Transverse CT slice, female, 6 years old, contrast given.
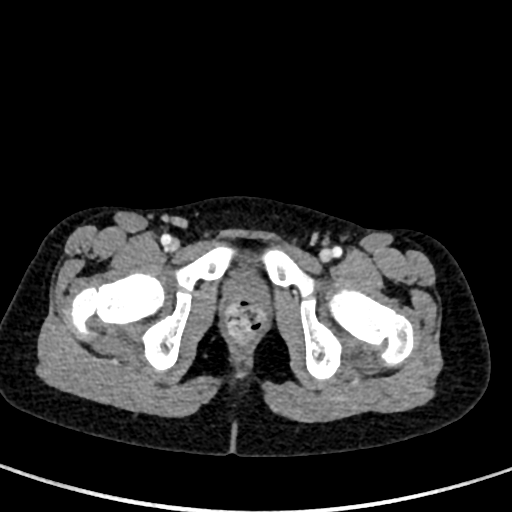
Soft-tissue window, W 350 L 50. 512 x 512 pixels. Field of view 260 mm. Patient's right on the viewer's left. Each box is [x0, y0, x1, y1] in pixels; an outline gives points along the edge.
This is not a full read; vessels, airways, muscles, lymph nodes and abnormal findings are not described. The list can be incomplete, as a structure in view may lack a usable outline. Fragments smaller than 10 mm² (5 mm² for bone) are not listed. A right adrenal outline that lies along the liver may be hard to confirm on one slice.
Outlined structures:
[{"structure": "right proximal femur", "location": ["outline 134,273 148,274 161,283 164,291 161,307 145,317 124,323 105,323 100,320 97,313 93,313 84,321 89,332 81,334 77,331 71,319 71,304 74,297 89,287 107,284"]},
{"structure": "rectum", "location": ["[223, 299, 267, 347]"]},
{"structure": "left proximal femur", "location": ["outline 342,288 361,292 372,300 398,312 410,323 413,332 412,349 403,360 396,364 382,360 380,354 388,346 387,337 379,343 366,341 352,334 335,319 328,301 336,291"]},
{"structure": "other bones", "location": ["outline 178,292 187,293 191,296 190,308 181,333 176,360 168,368 160,370 154,367 146,357 143,337 152,326 174,312", "outline 218,247 224,247 231,251 227,266 218,278 207,280 200,277 194,282 190,290 179,284 177,273 180,270", "outline 275,250 285,254 301,272 312,281 312,290 310,293 304,296 300,288 295,283 283,286 275,283 271,279 264,257 268,252", "[301, 299, 341, 379]"]},
{"structure": "outer skin contour", "location": ["outline 221,196 278,200 368,227 414,230 438,241 461,269 487,337 490,373 477,403 461,418 439,430 383,449 308,459 256,460 193,457 107,443 36,421 1,400 1,312 12,298 40,244 59,222 76,212 98,206 159,208"]}]